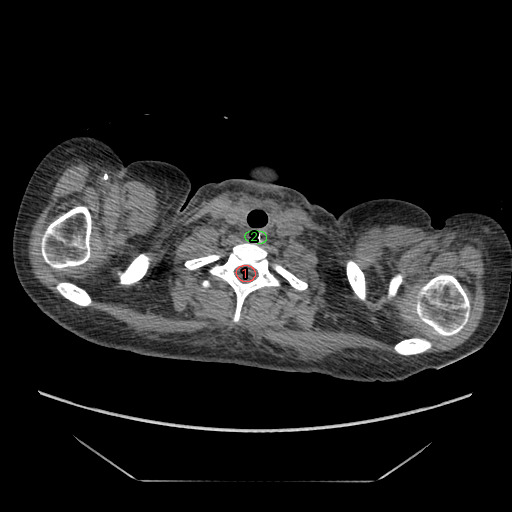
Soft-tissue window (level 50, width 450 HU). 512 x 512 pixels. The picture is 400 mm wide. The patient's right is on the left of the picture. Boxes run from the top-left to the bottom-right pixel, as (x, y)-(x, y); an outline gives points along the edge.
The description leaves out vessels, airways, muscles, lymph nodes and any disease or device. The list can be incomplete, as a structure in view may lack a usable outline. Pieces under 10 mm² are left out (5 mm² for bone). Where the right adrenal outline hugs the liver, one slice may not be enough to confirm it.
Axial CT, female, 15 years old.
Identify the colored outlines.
1: vertebral canal
2: esophagus
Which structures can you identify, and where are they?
Vertebral canal: (235, 265)-(255, 281)
Esophagus: (244, 230)-(266, 243); area 1.6 cm²
Bone: (42, 206)-(91, 267); (58, 283)-(89, 305); (121, 255)-(148, 283); outline (206, 256) (215, 256) (216, 259) (194, 269) (190, 269) (186, 266) (186, 263) (189, 260) (202, 258); outline (241, 244) (254, 244) (265, 252) (267, 269) (277, 283) (276, 285) (267, 285) (251, 291) (244, 298) (239, 311) (239, 317) (235, 319) (234, 317) (238, 304) (237, 295) (230, 284) (215, 275) (212, 272) (212, 269) (216, 266) (223, 265) (228, 260) (234, 248) with a hole (245, 263) (252, 265) (258, 272) (257, 277) (247, 284) (239, 281) (233, 272) (237, 266); outline (278, 266) (304, 282) (306, 284) (306, 287) (304, 289) (297, 289) (294, 287) (277, 271) (276, 268); (347, 262)-(365, 298); (390, 276)-(401, 294); (396, 338)-(429, 353); (416, 276)-(469, 335)
Body surface (skin): outline (76, 137) (94, 138) (128, 163) (157, 161) (170, 164) (198, 188) (253, 172) (266, 172) (333, 214) (372, 200) (399, 200) (420, 208) (436, 225) (461, 213) (487, 216) (502, 228) (511, 245) (510, 291) (501, 319) (486, 342) (472, 353) (442, 367) (425, 369) (397, 381) (358, 381) (317, 372) (158, 357) (89, 341) (61, 326) (32, 300) (20, 282) (14, 263) (14, 230) (28, 183) (52, 149)